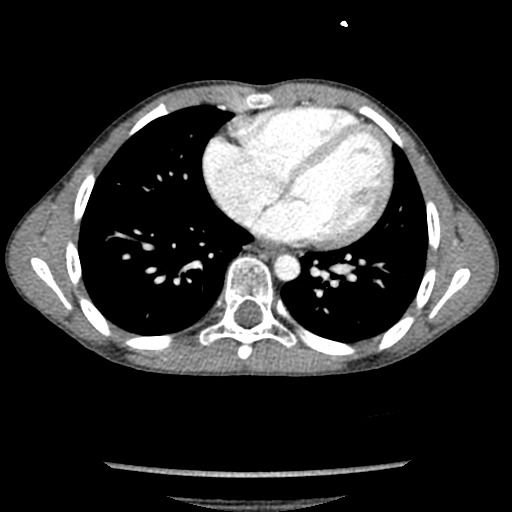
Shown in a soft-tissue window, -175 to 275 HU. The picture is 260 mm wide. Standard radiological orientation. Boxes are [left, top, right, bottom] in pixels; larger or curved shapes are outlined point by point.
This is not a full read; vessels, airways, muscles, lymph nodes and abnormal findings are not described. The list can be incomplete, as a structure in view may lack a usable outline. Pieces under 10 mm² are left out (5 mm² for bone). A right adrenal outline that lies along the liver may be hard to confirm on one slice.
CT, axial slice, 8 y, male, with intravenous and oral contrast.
On this slice:
| Organ or tissue | Where |
|---|---|
| Spinal canal | [235, 301, 261, 325] |
| Right lung | outline 194,106 212,106 231,115 203,148 201,178 213,205 246,231 250,239 226,261 221,288 200,317 181,329 166,333 130,331 109,319 88,292 78,249 82,219 96,181 119,149 154,120 with a hole 134,227 144,233 141,239 156,246 153,252 145,252 136,242 120,238 106,242 103,239 113,229 132,235 with a hole 124,251 132,254 130,260 120,259 119,255 with a hole 192,259 202,261 204,272 190,270 188,274 193,281 175,286 171,278 with a hole 148,265 156,265 158,273 166,273 166,281 156,286 152,282 153,275 143,272; 62.6 cm² |
| Left lung | outline 395,148 405,156 425,208 427,244 417,289 400,316 378,333 351,341 315,333 291,313 282,298 282,289 301,275 303,256 309,252 329,254 346,248 377,224 398,183 with a hole 347,251 354,261 363,257 368,262 367,268 358,269 356,282 329,288 318,299 311,289 319,286 319,280 307,272 311,261 317,257 320,265 325,267 with a hole 374,261 384,261 391,272 386,274 371,268 369,265 with a hole 372,277 380,277 386,287 383,290 373,284; 30.7 cm² |
| Heart | outline 294,108 347,112 375,128 387,142 391,176 385,204 374,224 352,241 329,247 307,247 263,237 230,219 210,192 203,172 203,159 217,132 244,116; 55.0 cm² |
| Esophagus | [253, 244, 278, 258] |
| Bones | outline 32,258 38,258 47,265 53,280 71,306 69,309 64,305 53,289 37,274 31,263; [66, 244, 80, 283]; outline 89,175 91,175 93,178 93,185 83,212 76,219 74,207 77,193 81,185; outline 83,299 86,300 105,320 108,330 108,333 106,335 99,331 84,314 81,306 81,301; [128, 336, 168, 350]; outline 160,104 163,104 167,112 151,119 140,128 131,133 136,123; outline 246,257 254,258 267,268 272,290 269,310 273,318 295,338 295,342 288,347 270,337 250,342 243,342 229,336 216,338 207,344 200,341 200,334 218,324 224,316 228,305 225,299 228,269 234,262 with a hole 245,299 252,299 258,303 263,314 262,322 249,330 241,328 233,320 234,311; [238, 345, 251, 358]; [245, 94, 273, 106]; outline 306,332 321,338 344,344 352,351 350,353 341,355 325,354 321,351 312,348 302,338 302,336 306,339 307,338; outline 363,106 370,108 385,119 393,127 395,132 400,137 402,141 401,143 397,143 370,117 361,113 359,110; outline 407,317 411,318 412,322 406,332 390,346 380,348 380,345 386,332; outline 430,270 433,270 435,272 433,286 426,302 423,305 419,306 417,302 418,291 422,280; [427, 203, 440, 247]; outline 461,268 466,268 469,271 470,275 468,280 442,304 433,317 430,317 429,315 432,310 447,291 454,274 |
| Skin surface | outline 300,78 347,84 391,109 413,130 451,186 483,223 495,246 498,270 490,294 470,316 412,355 376,369 317,376 179,375 134,369 94,353 49,321 19,294 3,261 6,244 14,228 100,133 122,114 161,90 187,82 236,80 270,83 |